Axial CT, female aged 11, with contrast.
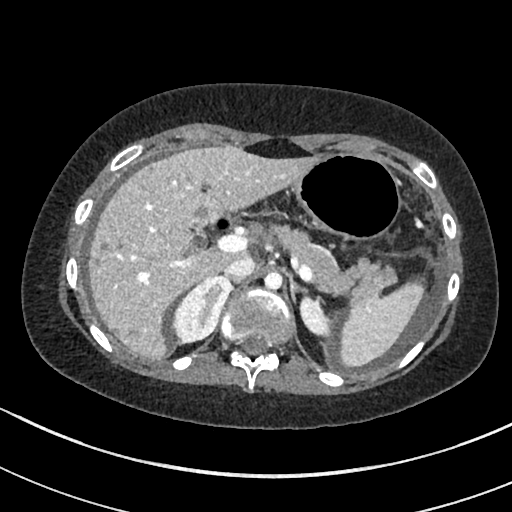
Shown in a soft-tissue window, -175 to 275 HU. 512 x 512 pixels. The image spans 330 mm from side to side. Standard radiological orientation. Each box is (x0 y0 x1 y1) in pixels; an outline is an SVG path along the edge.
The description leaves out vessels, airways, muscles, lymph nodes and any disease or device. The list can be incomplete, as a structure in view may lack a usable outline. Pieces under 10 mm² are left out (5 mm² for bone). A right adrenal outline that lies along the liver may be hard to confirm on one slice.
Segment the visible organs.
Vertebral canal at (243 335 265 356). The liver is at outline M214 146L238 148L270 159H317L289 187L243 209L218 213L195 233L189 243V256L215 246L226 253L246 250L249 257L228 263L222 271L201 279L181 293L161 317L164 354L158 358L144 357L123 344L100 317L89 277L94 233L112 197L135 172L179 152Z. Gallbladder at (193 235 203 242). The spleen is at outline M407 282L422 286L423 292L411 317L392 345L364 365L355 367L344 365L340 361L339 352L344 326L350 318L351 309L371 299L382 298Z. Stomach at outline M337 153L375 158L388 167L397 182L401 197L399 214L393 224L375 238L349 239L327 231L305 212L294 195L293 186L302 172L321 158Z. Pancreas: outline M277 225H288L293 230L305 233L310 244L322 250L341 271L355 264L359 258L368 257L373 264H379L382 268L389 265L397 276V281L385 287L379 296L350 305L349 297L320 291L316 287L311 268L282 249L274 231V226Z. Duodenum at (210 214 233 233). The right adrenal is at (231 276 240 283). The left adrenal is at outline M290 271L292 273V280L304 289L308 290V292H305L295 289V303L290 293Z. The right kidney is at (174 276 230 342). Left kidney at (300 296 330 337). The bone is at (66 259 77 286); (76 200 91 223); outline M92 326L96 327L106 337L111 347L109 350L105 349L94 338L90 330Z; outline M133 146H139L141 148L139 154L124 165L116 169H112L111 164L114 158L121 152Z; (174 357 191 369); (222 315 233 337); outline M234 352L252 361L260 356L265 357L270 354H274L277 357V365L273 369L260 370L255 376L253 386L250 387L248 384V377L245 370L242 367L234 365L232 363V354Z; outline M252 290H264L278 296L285 304L288 315L286 316L282 311L275 308L268 309L266 307L267 299L265 297L248 295V293Z; (320 372 342 385); (400 343 422 365); outline M420 164H424L431 171L435 180V185L433 187L425 183L414 172L415 168Z; (442 214 455 237); (448 275 459 299). Body surface (skin): outline M225 82L315 86L385 100L427 122L456 150L473 178L485 210L495 251L499 291L491 344L481 363L468 377L423 403L362 423L315 429H235L178 421L128 407L68 379L42 358L24 323L22 272L34 225L56 179L80 146L125 108L169 90Z.